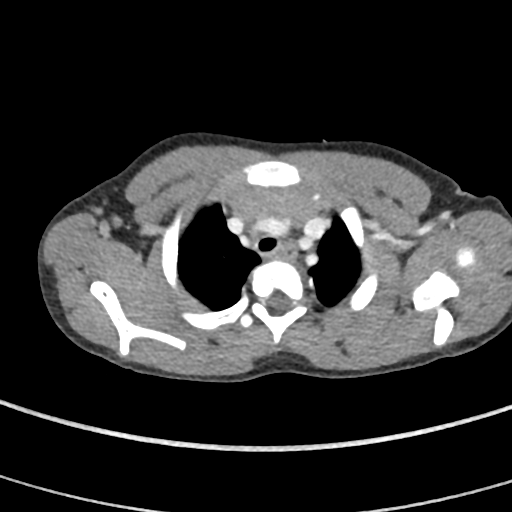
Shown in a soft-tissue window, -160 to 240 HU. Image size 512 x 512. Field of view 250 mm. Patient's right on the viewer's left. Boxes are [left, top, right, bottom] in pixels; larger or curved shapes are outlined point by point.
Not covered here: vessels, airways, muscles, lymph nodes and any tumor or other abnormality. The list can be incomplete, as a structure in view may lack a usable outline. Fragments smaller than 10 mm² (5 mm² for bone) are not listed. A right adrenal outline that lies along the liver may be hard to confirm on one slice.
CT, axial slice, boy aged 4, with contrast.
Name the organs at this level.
Vertebral canal, right lung, left lung, thymus and esophagus.
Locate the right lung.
Outline 215,206 221,210 227,231 237,239 242,248 258,258 239,288 238,299 220,309 211,307 195,295 186,286 178,268 180,247 186,233 204,213.
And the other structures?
Vertebral canal: outline 275,291 282,292 289,299 289,305 285,312 281,315 273,314 268,309 266,303 266,299 268,296
Left lung: outline 338,221 345,227 349,235 349,245 357,253 358,267 351,286 335,302 328,305 323,303 318,296 311,270 320,262 319,249 322,239
Thymus: outline 248,185 293,187 315,206 317,213 307,221 296,221 274,211 262,209 249,222 245,222 235,215 228,201
Esophagus: [280, 242, 298, 261]
Bone: outline 95,281 104,282 112,289 125,318 129,322 146,329 173,336 185,343 184,348 181,349 152,337 136,336 129,341 128,351 126,354 123,354 120,351 120,337 117,328 103,304 90,291 90,287; outline 177,219 179,219 179,224 177,232 175,283 174,285 172,285 167,280 163,270 162,252 166,231 174,225; outline 244,297 247,299 247,304 234,321 220,324 211,329 197,327 190,323 184,317 184,314 188,313 203,314 219,312 230,308; [241, 315, 251, 326]; outline 261,162 282,162 290,166 293,166 297,170 299,180 295,183 283,186 273,185 264,181 257,180 248,181 248,174 245,171 245,169; outline 274,261 288,264 293,273 299,279 302,288 300,298 291,298 278,287 274,287 267,296 263,297 256,294 253,290 252,282 254,271 257,268; outline 255,303 262,305 267,313 272,317 283,316 298,306 304,307 306,310 302,315 295,319 286,327 282,332 279,340 275,342 272,331 253,312 252,306; outline 349,207 355,209 361,223 363,233 363,242 361,245 357,244 341,216 341,213 346,208; outline 372,275 374,275 376,279 375,291 370,300 361,309 356,310 352,307 351,304 352,297 362,283; outline 436,271 443,273 455,283 458,288 458,294 456,296 445,298 437,306 424,310 418,310 416,309 413,301 414,291; outline 438,308 446,310 453,320 451,331 445,341 441,344 436,344 434,342 435,322 438,316; [458, 250, 473, 265]
Body surface (skin): outline 185,132 214,132 269,141 375,142 412,156 470,192 497,200 509,208 511,214 510,328 456,357 404,371 353,379 280,373 233,383 182,381 130,371 79,347 58,327 42,295 38,275 38,249 42,235 53,217 69,202 119,172 150,146